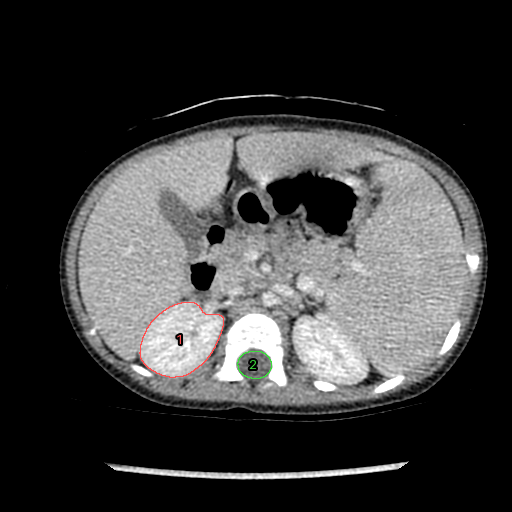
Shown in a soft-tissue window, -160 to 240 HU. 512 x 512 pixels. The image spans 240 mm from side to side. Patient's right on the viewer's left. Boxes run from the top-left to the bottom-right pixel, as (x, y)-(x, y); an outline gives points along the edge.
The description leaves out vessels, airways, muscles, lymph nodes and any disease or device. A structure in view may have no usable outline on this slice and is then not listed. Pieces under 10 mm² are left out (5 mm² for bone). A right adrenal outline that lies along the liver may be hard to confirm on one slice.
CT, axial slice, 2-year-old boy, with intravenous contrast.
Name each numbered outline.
1: right kidney
2: spinal canal
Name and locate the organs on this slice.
Spinal canal at (237, 351)-(271, 378). Liver at outline (220, 137) (230, 137) (233, 145) (227, 184) (215, 199) (196, 211) (167, 184) (160, 184) (153, 192) (156, 215) (185, 252) (186, 291) (150, 318) (139, 339) (135, 357) (128, 360) (103, 340) (82, 298) (79, 255) (88, 218) (107, 188) (142, 159) (173, 146); outline (280, 131) (326, 134) (371, 148) (383, 156) (350, 167) (309, 165) (263, 179) (249, 175) (240, 161) (240, 139) (253, 134). The gallbladder is at outline (163, 187) (170, 189) (176, 194) (188, 207) (200, 224) (203, 232) (203, 244) (200, 250) (191, 251) (169, 227) (156, 209) (156, 192) (158, 189). The spleen is at outline (388, 157) (413, 162) (441, 188) (457, 219) (465, 254) (464, 286) (451, 324) (420, 364) (398, 375) (386, 375) (375, 367) (325, 301) (329, 287) (352, 259) (358, 233) (380, 201) (382, 191) (376, 179) (376, 169). The stomach is at outline (303, 168) (344, 171) (364, 184) (368, 193) (367, 208) (347, 243) (332, 244) (313, 236) (304, 228) (298, 214) (277, 216) (262, 231) (244, 227) (234, 216) (232, 202) (239, 191). Pancreas: (222, 236)-(263, 282); (293, 253)-(336, 280). Duodenum at outline (221, 219) (230, 220) (234, 224) (234, 228) (225, 237) (219, 257) (219, 269) (222, 276) (221, 287) (215, 294) (209, 297) (196, 297) (188, 291) (188, 265) (201, 251) (208, 225) (215, 220). The small intestine is at outline (281, 218) (295, 218) (303, 234) (307, 238) (337, 248) (337, 257) (332, 258) (328, 255) (311, 250) (297, 250) (291, 257) (291, 271) (282, 276) (272, 275) (271, 273) (275, 260) (266, 250) (265, 234). Large intestine at outline (232, 176) (235, 178) (234, 187) (231, 193) (224, 201) (223, 215) (217, 217) (208, 210) (208, 207) (225, 192). Right kidney: outline (181, 302) (194, 302) (206, 314) (221, 315) (223, 326) (215, 347) (201, 365) (186, 375) (169, 377) (156, 373) (143, 363) (139, 353) (140, 344) (150, 322) (169, 306). Left kidney at outline (317, 310) (328, 313) (363, 351) (369, 364) (369, 372) (363, 380) (352, 384) (330, 383) (312, 374) (298, 359) (292, 344) (294, 323) (300, 316) (312, 315). The bones are at (133, 366)-(150, 375); outline (250, 313) (263, 314) (277, 325) (281, 338) (281, 342) (278, 345) (283, 351) (281, 364) (286, 380) (284, 385) (278, 385) (269, 377) (272, 369) (271, 357) (264, 350) (253, 346) (248, 347) (236, 359) (235, 364) (242, 377) (241, 379) (224, 380) (215, 375) (224, 364) (225, 348) (228, 343) (227, 334) (230, 328) (235, 322); (314, 381)-(334, 391); (375, 375)-(403, 392); (440, 321)-(459, 353); (466, 255)-(478, 270). Skin surface: outline (261, 113) (340, 118) (384, 128) (434, 153) (456, 172) (469, 190) (481, 217) (487, 248) (483, 301) (474, 329) (460, 355) (448, 371) (423, 393) (390, 405) (329, 415) (175, 408) (152, 402) (125, 387) (95, 361) (78, 338) (62, 298) (60, 251) (72, 211) (92, 180) (124, 153) (163, 134) (217, 118).